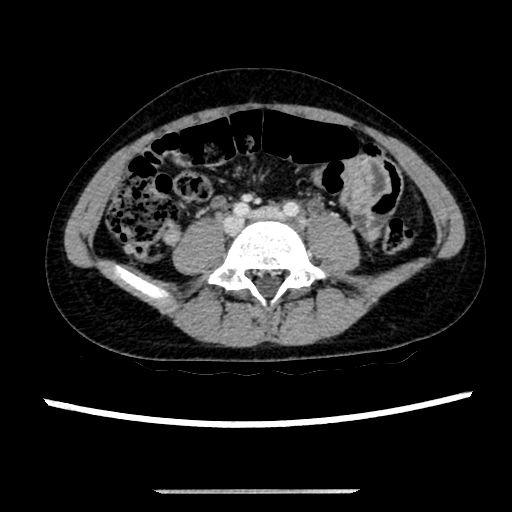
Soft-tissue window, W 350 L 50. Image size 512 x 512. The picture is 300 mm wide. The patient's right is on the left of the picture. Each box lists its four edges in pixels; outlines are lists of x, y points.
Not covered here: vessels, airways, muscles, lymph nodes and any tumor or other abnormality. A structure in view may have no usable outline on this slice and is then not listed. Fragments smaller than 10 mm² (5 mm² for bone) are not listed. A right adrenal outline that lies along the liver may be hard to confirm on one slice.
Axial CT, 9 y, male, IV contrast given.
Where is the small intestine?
Outline (176, 130) (179, 136) (179, 143) (177, 147) (172, 153) (169, 153) (165, 157) (163, 165) (161, 167) (156, 167) (141, 153) (141, 151) (153, 139) (158, 136) (169, 131); left=154, top=172, right=173, bottom=193; left=162, top=224, right=182, bottom=246; outline (364, 140) (373, 141) (387, 150) (399, 166) (404, 181) (403, 194) (395, 211) (387, 219) (381, 235) (370, 242) (362, 239) (347, 209) (340, 206) (340, 195) (330, 195) (310, 181) (310, 171) (314, 166) (356, 157); 23.9 cm².
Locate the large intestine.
Outline (136, 155) (143, 156) (157, 170) (153, 177) (153, 189) (172, 196) (181, 210) (177, 222) (168, 226) (159, 239) (150, 244) (147, 253) (162, 256) (151, 263) (137, 261) (124, 252) (123, 244) (108, 230) (104, 222) (112, 193) (124, 170); outline (250, 108) (271, 108) (312, 120) (347, 125) (357, 134) (359, 150) (348, 159) (332, 159) (306, 166) (295, 165) (262, 151) (238, 154) (219, 165) (192, 168) (210, 182) (213, 195) (208, 200) (198, 202) (181, 198) (174, 190) (174, 177) (186, 168) (175, 157) (181, 141) (179, 131); left=381, top=216, right=417, bottom=255; 51.2 cm².
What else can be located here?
Bones: outline (117, 266) (150, 283) (161, 291) (162, 290) (166, 294) (160, 297) (154, 297) (143, 292) (123, 279) (117, 272); outline (270, 221) (284, 224) (296, 233) (309, 262) (321, 270) (324, 276) (315, 278) (307, 286) (288, 287) (272, 301) (290, 271) (287, 268) (248, 268) (244, 275) (255, 286) (264, 304) (248, 288) (226, 289) (222, 285) (210, 283) (208, 280) (211, 274) (224, 263) (234, 241) (242, 231) (257, 222)
Skin surface: outline (228, 68) (280, 68) (331, 82) (393, 119) (453, 172) (475, 208) (485, 246) (485, 268) (479, 291) (454, 323) (428, 339) (379, 353) (239, 363) (159, 362) (128, 357) (93, 343) (67, 322) (52, 299) (45, 270) (50, 223) (66, 187) (94, 151) (149, 101) (185, 80)